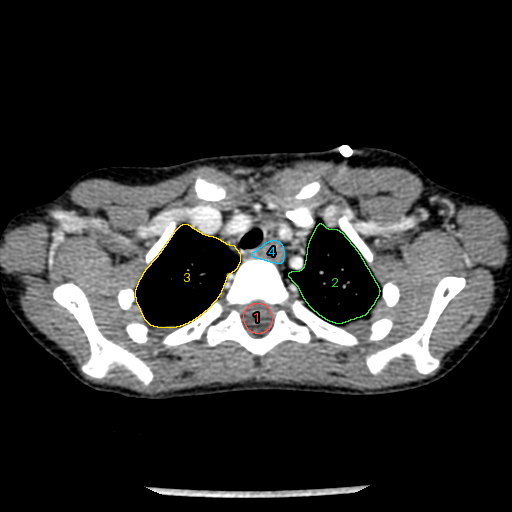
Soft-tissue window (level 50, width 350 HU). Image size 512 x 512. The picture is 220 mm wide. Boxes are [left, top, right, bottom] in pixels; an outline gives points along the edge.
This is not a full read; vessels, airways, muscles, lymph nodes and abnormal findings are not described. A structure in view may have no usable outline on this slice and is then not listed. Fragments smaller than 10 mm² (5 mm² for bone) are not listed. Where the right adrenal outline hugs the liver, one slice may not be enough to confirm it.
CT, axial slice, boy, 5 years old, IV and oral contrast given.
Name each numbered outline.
1: spinal canal
2: left lung
3: right lung
4: esophagus
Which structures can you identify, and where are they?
- Spinal canal: [243, 303, 272, 333]
- Right lung: outline 182,224 234,245 240,253 240,262 227,276 217,299 198,317 176,327 153,326 140,311 135,289 145,269
- Left lung: outline 319,223 344,234 377,283 379,295 365,315 342,323 325,319 308,305 288,276 289,272 298,271 304,266 309,240
- Esophagus: [251, 240, 284, 263]
- Skeleton: outline 70,283 83,292 94,323 101,335 142,362 152,374 149,382 145,383 123,363 115,362 114,366 108,368 101,377 92,376 83,370 82,368 90,360 92,353 88,337 74,315 53,296 56,288; [118, 289, 133, 309]; [127, 323, 147, 343]; outline 171,221 175,224 172,233 157,254 149,262 147,262 146,255 161,237 165,229 165,226; outline 215,303 219,304 221,307 221,311 219,315 204,328 198,338 177,345 169,345 164,342 164,340 170,334 196,320; [195, 179, 225, 201]; outline 233,311 238,313 246,333 254,339 261,339 271,331 274,326 276,314 280,311 283,311 291,322 300,327 305,327 308,331 309,339 307,342 285,339 263,354 254,353 238,341 232,339 225,339 214,345 210,345 207,337 209,328 225,320; [227, 260, 287, 303]; outline 297,301 304,308 324,322 339,328 353,336 356,342 351,345 343,345 330,341 324,337 318,336 303,320 297,317 294,313 292,306; [296, 182, 319, 199]; outline 344,216 347,217 347,221 370,251 372,255 371,261 368,261 341,228 339,220; outline 445,277 463,278 465,284 446,304 429,335 428,352 432,358 437,360 437,366 427,373 422,373 417,369 414,358 409,353 403,352 398,356 390,358 375,373 372,372 367,364 367,360 371,356 411,337 423,325 429,313 435,289; [370, 318, 392, 340]; [383, 283, 399, 306]
- Outer skin contour: outline 339,146 366,146 396,153 437,182 491,205 510,221 510,298 476,346 454,368 433,382 404,391 373,395 254,390 165,399 129,397 93,388 76,378 29,335 1,298 1,227 91,171 116,166 163,166 219,155 305,152